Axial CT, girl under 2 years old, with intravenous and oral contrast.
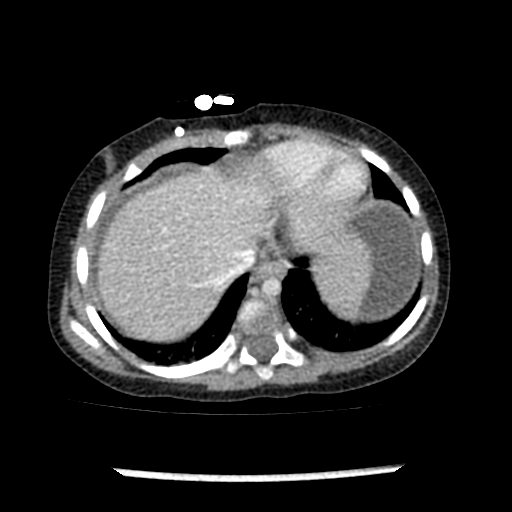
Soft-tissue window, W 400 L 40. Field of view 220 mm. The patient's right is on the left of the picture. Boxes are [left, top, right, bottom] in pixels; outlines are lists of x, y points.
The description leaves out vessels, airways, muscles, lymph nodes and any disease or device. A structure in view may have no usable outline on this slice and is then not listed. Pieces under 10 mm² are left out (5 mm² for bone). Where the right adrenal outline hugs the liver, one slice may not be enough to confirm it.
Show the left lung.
Outline 291,270 305,273 325,309 334,318 353,328 386,322 408,307 407,312 389,332 370,345 356,349 329,349 300,333 286,315 282,303 282,290 283,282; outline 373,166 380,170 390,180 400,194 402,198 402,203 399,203 388,198 378,197 374,193 372,183.
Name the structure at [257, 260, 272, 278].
Esophagus.
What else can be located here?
- Spinal canal: [248, 334, 276, 360]
- Right lung: outline 128,340 143,342 166,349 168,352 169,361 167,363 158,363 138,355 126,344; outline 188,148 215,148 222,150 223,153 213,161 208,163 199,163 194,161 177,161 162,165 148,175 144,177 141,176 157,159 162,156 177,150; outline 242,276 246,278 245,292 237,307 234,319 227,334 212,351 203,355 197,355 195,353 196,341 194,335 214,312 231,285
- Heart: outline 288,139 310,140 346,152 365,164 369,176 365,193 350,216 303,237 293,237 274,224 269,213 267,188 248,174 252,161 261,151
- Right nipple region: [98, 147, 116, 175]
- Liver: outline 210,171 239,172 265,188 268,234 256,243 253,263 227,284 216,304 196,328 168,340 132,337 115,323 100,295 98,259 106,234 120,209 137,194 177,176; outline 340,227 351,228 363,238 372,261 369,282 358,312 351,320 340,316 324,299 311,268 316,255 311,251 297,252 292,248 293,244 301,240
- Bones: [71, 322, 98, 347]; [76, 247, 88, 283]; outline 88,306 93,307 109,333 116,348 108,343 93,326 86,311 86,308; [87, 192, 105, 227]; [125, 165, 139, 179]; outline 229,336 233,337 235,347 227,360 220,367 212,368 193,375 177,378 157,375 142,367 143,365 156,367 172,367 196,362 213,353; [224, 131, 248, 145]; [241, 349, 254, 363]; [271, 334, 302, 365]; [364, 152, 386, 169]; outline 423,297 425,298 423,309 412,326 399,339 387,344 391,336 405,321; [404, 191, 417, 213]; [422, 236, 431, 260]
- Skin surface: outline 283,105 306,106 340,114 378,130 403,150 425,177 439,205 449,247 447,302 441,322 428,345 397,373 335,393 304,392 289,396 195,401 173,396 141,397 115,389 93,377 58,346 48,321 48,280 54,231 62,205 75,180 97,154 120,137 153,120 225,118 257,106